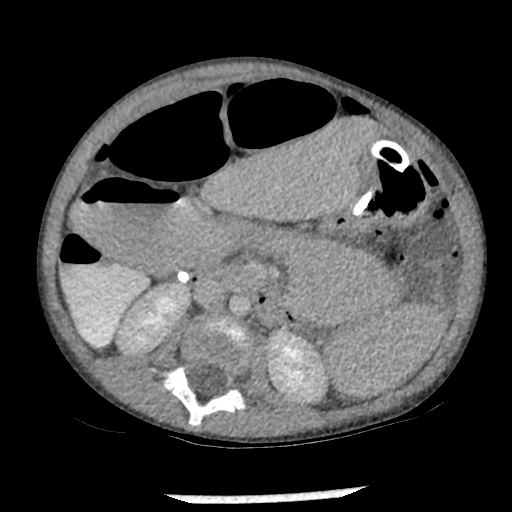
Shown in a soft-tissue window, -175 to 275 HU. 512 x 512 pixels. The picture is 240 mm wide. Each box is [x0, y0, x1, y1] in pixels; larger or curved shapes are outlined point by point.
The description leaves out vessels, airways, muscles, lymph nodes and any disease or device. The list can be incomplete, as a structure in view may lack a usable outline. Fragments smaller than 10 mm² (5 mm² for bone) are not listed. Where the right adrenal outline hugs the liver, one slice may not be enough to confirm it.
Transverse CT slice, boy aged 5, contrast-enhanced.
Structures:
| Label | Position |
|---|---|
| Large bowel | outline 272,76 304,79 326,87 337,98 337,114 319,129 291,141 266,149 235,151 227,163 213,174 177,187 210,212 331,238 360,248 385,269 393,282 397,302 432,304 447,309 444,332 425,362 408,380 383,393 353,397 335,389 322,351 333,326 297,317 285,298 288,269 271,256 254,249 238,251 210,267 181,268 163,276 153,276 148,286 124,311 110,341 100,348 88,344 80,336 66,306 58,276 58,254 69,208 91,181 118,172 93,161 101,143 132,119 166,103 228,83 |
| Right kidney | outline 166,283 180,283 188,287 190,298 187,307 169,332 153,348 138,355 123,353 117,347 116,337 124,316 143,294 |
| Duodenum | [172, 270, 206, 285]; [252, 289, 276, 323] |
| Vertebral canal | [192, 364, 225, 395] |
| Liver | outline 350,117 374,120 397,137 377,136 361,149 355,160 359,187 348,205 320,216 285,221 224,211 201,198 203,186 230,164 290,144 |
| Pancreas | [208, 264, 260, 292] |
| Left kidney | outline 274,330 283,330 303,338 319,355 327,376 327,388 320,401 301,402 284,395 275,387 268,366 268,342 |
| Small bowel | [276, 295, 304, 326]; outline 418,158 428,164 441,183 461,237 462,272 452,312 439,303 399,301 389,271 354,241 359,234 372,229 409,228 424,216 430,203 430,191 417,164 |
| Stomach | outline 379,138 396,140 410,155 428,192 424,213 406,227 372,227 345,233 323,231 320,222 324,218 351,206 368,190 371,176 365,149 372,140 |
| Gallbladder | [361, 172, 369, 189] |
| Bone | outline 178,368 183,369 187,386 194,395 195,401 199,406 203,407 213,399 219,398 231,390 236,390 242,399 244,406 243,408 235,408 232,412 227,410 217,410 203,415 197,425 191,424 189,422 191,416 190,411 183,402 164,385 168,378 168,374; [227, 328, 242, 339] |
| Body surface (skin) | outline 242,56 294,64 397,106 441,140 473,190 486,242 485,287 475,326 456,365 436,391 415,408 393,419 340,435 294,443 233,443 177,433 143,421 100,395 71,366 48,327 37,283 40,225 54,182 78,141 108,108 148,80 195,62 |